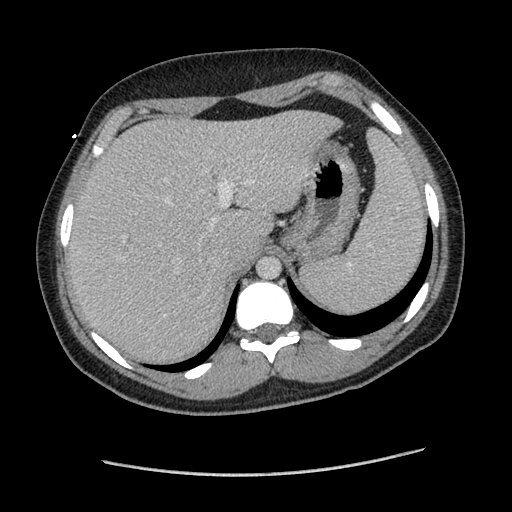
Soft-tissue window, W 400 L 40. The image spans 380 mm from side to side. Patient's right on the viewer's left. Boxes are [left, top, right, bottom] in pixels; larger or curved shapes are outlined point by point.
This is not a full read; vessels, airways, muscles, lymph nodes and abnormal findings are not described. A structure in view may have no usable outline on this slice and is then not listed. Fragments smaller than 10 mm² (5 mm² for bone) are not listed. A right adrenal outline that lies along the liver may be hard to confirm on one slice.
Axial CT, 16 y, boy, contrast-enhanced.
Outlined structures:
Vertebral canal: [258, 323, 276, 342]
Right lung: outline 233,298 235,301 233,318 225,334 215,349 200,363 188,369 182,369 180,371 164,370 163,368 165,366 179,364 181,362 185,362 197,356 212,342 222,327 222,324 226,317 226,313 228,311 228,307
Left lung: outline 428,239 431,243 431,257 422,283 399,314 373,331 359,335 334,335 329,333 314,323 292,297 290,284 306,300 330,314 356,316 373,310 394,298 414,277 422,261
Liver: outline 296,110 327,114 339,119 341,124 321,143 298,202 273,217 261,246 233,278 221,319 209,342 188,358 153,363 127,354 104,338 87,319 78,297 72,263 72,226 84,183 113,142 124,131 153,120 181,118 243,122
Spleen: outline 370,128 382,132 409,166 423,211 423,246 414,269 401,287 369,307 345,312 318,301 302,283 300,270 308,264 343,256 356,234 377,181 376,163 367,140
Stomach: outline 328,139 340,143 355,166 359,206 349,235 336,252 302,259 281,245 280,234 302,213 307,200 305,187 310,171 322,144
Bone: [60, 205, 73, 244]; outline 93,333 98,335 115,349 125,362 130,366 123,366 111,358 96,343 92,336; [94, 146, 102, 155]; outline 206,363 208,363 210,366 200,376 196,378 186,377 186,372; [237, 282, 292, 329]; outline 292,331 297,332 299,339 294,343 282,346 275,353 272,361 270,361 263,352 257,350 246,350 240,345 243,339 247,340 249,343 257,340 263,344 270,345 279,337 286,336; [330, 339, 360, 350]; outline 374,103 378,104 394,119 400,128 400,133 396,133 388,129 384,125 372,108 372,105; outline 425,284 427,284 428,287 426,296 422,304 418,310 407,321 405,321 412,301; [425, 185, 439, 225]
Body surface (skin): outline 257,48 319,48 348,56 362,65 431,135 451,168 463,212 463,269 455,310 448,326 433,343 375,380 324,399 234,415 184,415 145,407 120,397 87,376 63,349 44,303 36,267 36,238 42,210 89,111 110,87 139,70 173,58